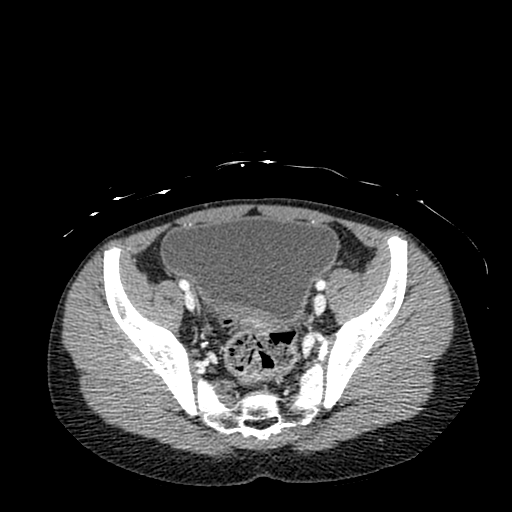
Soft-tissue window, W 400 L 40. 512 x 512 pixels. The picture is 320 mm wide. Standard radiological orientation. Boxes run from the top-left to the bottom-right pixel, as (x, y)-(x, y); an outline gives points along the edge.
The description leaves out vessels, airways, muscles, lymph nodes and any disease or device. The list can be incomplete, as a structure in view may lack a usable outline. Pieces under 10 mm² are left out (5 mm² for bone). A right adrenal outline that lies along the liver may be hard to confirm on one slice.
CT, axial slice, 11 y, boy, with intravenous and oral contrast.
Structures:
Large intestine: outline (248, 317) (258, 318) (270, 323) (246, 327) (236, 330) (229, 334) (220, 321) (221, 319) (237, 320)
Urinary bladder: outline (241, 217) (319, 224) (328, 227) (337, 238) (335, 258) (309, 286) (303, 311) (292, 323) (278, 324) (256, 315) (218, 315) (204, 305) (191, 280) (174, 273) (164, 262) (162, 240) (171, 230)
Rectum: outline (265, 325) (292, 326) (298, 329) (302, 336) (301, 348) (292, 364) (278, 377) (261, 383) (242, 384) (225, 364) (226, 344) (240, 331)
Bones: outline (112, 248) (120, 250) (120, 281) (130, 303) (144, 318) (169, 330) (185, 350) (197, 412) (194, 415) (181, 406) (161, 375) (151, 367) (147, 358) (118, 325) (110, 311) (104, 287) (103, 261) (104, 253); outline (200, 380) (212, 387) (218, 401) (228, 409) (228, 414) (223, 411) (217, 415) (210, 414) (207, 416) (209, 421) (217, 423) (225, 430) (238, 428) (240, 426) (238, 418) (244, 413) (242, 401) (249, 396) (258, 394) (275, 397) (275, 406) (280, 420) (283, 423) (292, 423) (294, 425) (285, 426) (277, 433) (271, 433) (266, 439) (259, 439) (251, 434) (244, 436) (240, 431) (230, 433) (220, 431) (204, 420) (203, 415) (205, 413) (198, 407) (197, 386) with a hole (274, 415) (280, 420) (264, 430) (256, 430) (242, 424) (243, 420) (247, 418) (252, 420) (268, 420); outline (316, 364) (318, 364) (322, 370) (322, 396) (319, 403) (315, 406) (317, 411) (308, 423) (303, 424) (301, 422) (306, 418) (308, 414) (312, 414) (314, 410) (309, 408) (296, 412) (292, 409) (291, 405) (301, 394) (300, 392) (303, 385) (303, 376); outline (392, 236) (404, 240) (407, 245) (406, 285) (401, 305) (355, 368) (338, 399) (328, 408) (323, 402) (328, 360) (336, 334) (347, 321) (367, 311) (383, 291) (391, 266) (387, 241)
Skin surface: outline (273, 197) (311, 200) (362, 212) (392, 222) (419, 239) (442, 266) (463, 308) (478, 365) (473, 389) (439, 433) (414, 455) (386, 469) (352, 479) (323, 483) (259, 479) (235, 486) (198, 487) (150, 479) (103, 459) (63, 423) (48, 392) (48, 340) (56, 306) (68, 280) (98, 243) (131, 224) (215, 200)